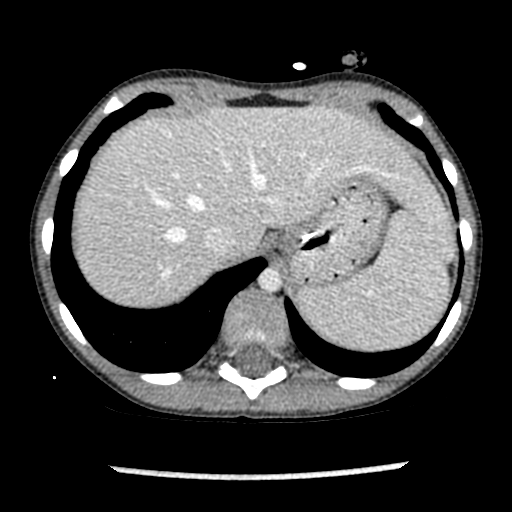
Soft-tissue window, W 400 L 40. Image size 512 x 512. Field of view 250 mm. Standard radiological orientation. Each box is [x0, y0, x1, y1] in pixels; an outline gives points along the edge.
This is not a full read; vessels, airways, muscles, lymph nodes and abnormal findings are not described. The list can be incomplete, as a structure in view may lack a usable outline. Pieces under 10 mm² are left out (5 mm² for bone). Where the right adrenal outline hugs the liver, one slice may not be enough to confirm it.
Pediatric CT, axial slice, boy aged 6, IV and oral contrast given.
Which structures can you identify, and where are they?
Right lung at outline 143,94 160,94 168,102 147,107 113,129 87,160 87,168 73,196 69,251 84,282 102,300 114,306 147,312 183,304 221,272 255,258 265,263 229,298 215,337 201,356 190,365 174,371 129,369 103,355 84,334 62,300 52,272 54,215 62,181 102,121. Liver: outline 170,106 337,109 369,121 404,147 432,182 449,217 453,254 448,255 443,250 419,212 381,185 361,178 359,187 340,188 334,192 312,220 294,227 266,226 257,248 247,259 220,267 177,301 140,307 108,299 87,279 76,257 73,222 80,190 93,160 120,129 148,112. Vertebral canal at [235, 344, 272, 375]. Stomach at outline 364,188 377,189 385,201 383,231 371,256 348,275 302,283 288,280 262,245 287,230 312,224 336,194. Left lung at outline 287,302 290,302 301,321 318,338 348,352 358,354 393,352 409,348 433,332 436,335 417,358 396,371 370,377 341,375 315,363 298,346 290,327 286,310; outline 381,105 385,105 390,108 396,116 410,126 416,128 423,135 423,137 429,143 441,165 441,169 448,182 449,189 436,174 436,171 432,166 426,152 419,145 405,137 387,122 380,111 379,107. The spleen is at outline 404,209 421,218 443,254 455,259 453,285 443,312 424,334 400,347 366,351 327,341 300,315 291,293 301,287 333,284 364,270 377,257 392,216. Bone at [41, 219, 53, 252]; [59, 150, 77, 175]; [59, 304, 85, 343]; [104, 97, 122, 113]; [142, 373, 179, 384]; outline 224,363 226,363 236,370 242,377 246,377 252,380 263,378 279,367 282,367 285,370 286,375 281,380 264,387 256,397 251,399 240,386 227,380 219,374 220,366; [339, 378, 373, 389]; [410, 115, 422, 125]; [435, 302, 460, 345]; [443, 160, 457, 184]; [459, 220, 472, 249]. Body surface (skin): outline 169,68 200,70 264,82 330,70 355,70 374,74 393,84 424,109 461,164 481,223 481,260 473,307 458,339 434,367 401,392 376,405 306,421 270,422 186,417 153,411 126,399 75,357 48,318 34,274 30,223 36,200 59,151 110,91 140,74.